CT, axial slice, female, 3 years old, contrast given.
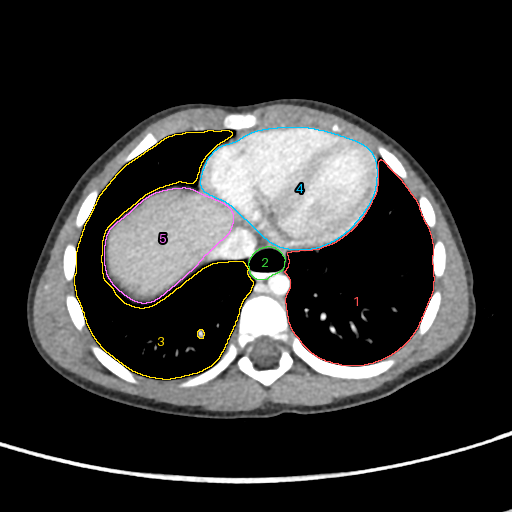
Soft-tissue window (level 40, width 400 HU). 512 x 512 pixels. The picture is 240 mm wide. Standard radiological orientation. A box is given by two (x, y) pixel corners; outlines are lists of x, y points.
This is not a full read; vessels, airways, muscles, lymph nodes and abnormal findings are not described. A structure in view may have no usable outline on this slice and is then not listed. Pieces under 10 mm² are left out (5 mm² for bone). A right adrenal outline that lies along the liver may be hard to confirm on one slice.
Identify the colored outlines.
1: left lung
2: esophagus
3: right lung
4: heart
5: liver
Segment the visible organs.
[{"structure": "right lung", "location": ["outline (207, 130) (229, 130) (232, 135) (205, 157) (193, 183) (179, 181) (146, 194) (107, 228) (102, 241) (103, 277) (125, 303) (140, 308) (155, 304) (212, 263) (243, 261) (253, 285) (241, 304) (223, 351) (211, 366) (170, 379) (149, 377) (123, 365) (92, 335) (76, 296) (76, 251) (99, 195) (126, 164) (168, 136)"], "area": "43.3 cm²"},
{"structure": "left lung", "location": ["outline (380, 159) (416, 199) (429, 228) (433, 243) (433, 291) (417, 329) (402, 347) (373, 363) (341, 365) (311, 353) (290, 327) (285, 303) (290, 287) (290, 280) (284, 272) (289, 262) (287, 252) (318, 249) (350, 231) (362, 218) (376, 193)"], "area": "42.5 cm²"},
{"structure": "heart", "location": ["outline (277, 127) (308, 127) (338, 134) (363, 144) (375, 158) (376, 186) (369, 205) (348, 231) (330, 243) (311, 249) (279, 247) (264, 238) (230, 205) (201, 188) (202, 170) (214, 150) (251, 132)"], "area": "35.2 cm²"},
{"structure": "esophagus", "location": ["(248, 246)-(285, 279)"], "area": "2.1 cm²"},
{"structure": "liver", "location": ["outline (182, 187) (227, 205) (233, 213) (231, 229) (191, 271) (159, 298) (146, 303) (134, 301) (119, 291) (106, 274) (106, 235) (117, 221) (149, 195)"], "area": "21.9 cm²"},
{"structure": "bones", "location": ["(63, 245)-(75, 279)", "(66, 296)-(83, 329)", "(76, 192)-(96, 226)", "outline (94, 348) (100, 349) (125, 368) (130, 373) (134, 381) (132, 382) (125, 380) (107, 368) (94, 353)", "(127, 134)-(156, 159)", "outline (232, 345) (236, 349) (234, 357) (215, 376) (207, 381) (196, 385) (183, 385) (217, 365) (227, 354)", "(225, 115)-(255, 129)", "(238, 296)-(286, 346)", "outline (284, 352) (286, 352) (289, 355) (292, 360) (292, 363) (287, 370) (268, 385) (265, 385) (260, 381) (254, 379) (240, 369) (238, 365) (240, 359) (246, 357) (251, 362) (252, 367) (256, 371) (275, 370) (279, 367) (279, 362)", "outline (294, 339) (297, 339) (299, 343) (309, 353) (318, 359) (339, 366) (360, 367) (377, 364) (389, 360) (393, 362) (386, 370) (377, 375) (366, 378) (342, 378) (331, 376) (317, 371) (299, 356) (293, 348)", "(379, 148)-(405, 177)", "(420, 197)-(435, 226)", "(420, 292)-(440, 333)", "(433, 242)-(445, 275)"]},
{"structure": "skin surface", "location": ["outline (279, 99) (313, 100) (351, 112) (398, 143) (432, 180) (453, 217) (471, 268) (475, 316) (461, 348) (439, 368) (364, 407) (331, 415) (282, 415) (254, 421) (200, 421) (154, 413) (96, 395) (62, 376) (47, 363) (34, 344) (27, 320) (27, 301) (32, 275) (48, 234) (82, 175) (123, 135) (163, 110) (185, 104) (239, 106)"]}]